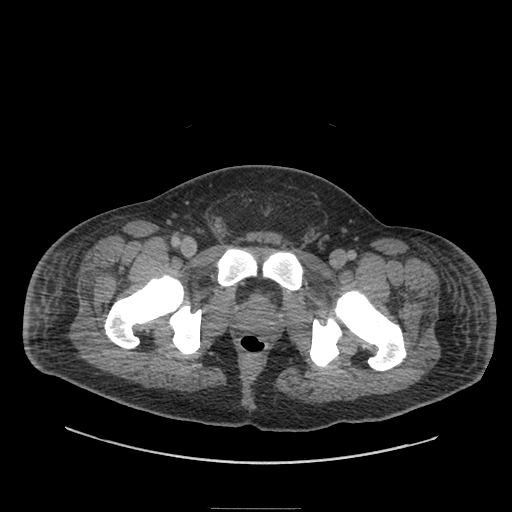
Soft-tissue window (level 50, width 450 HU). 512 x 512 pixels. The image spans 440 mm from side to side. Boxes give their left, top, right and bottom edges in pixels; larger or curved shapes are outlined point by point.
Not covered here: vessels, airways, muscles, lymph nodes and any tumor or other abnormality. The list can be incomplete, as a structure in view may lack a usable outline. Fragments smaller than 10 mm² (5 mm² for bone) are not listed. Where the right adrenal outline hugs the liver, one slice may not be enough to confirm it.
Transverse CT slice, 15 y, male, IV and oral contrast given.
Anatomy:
- Rectum: left=237, top=334, right=268, bottom=376
- Prostate: left=235, top=303, right=277, bottom=335
- Right proximal femur: outline (167, 275) (176, 278) (183, 287) (183, 297) (180, 303) (167, 313) (134, 323) (130, 329) (139, 342) (133, 347) (125, 348) (117, 344) (105, 330) (106, 319) (114, 304) (138, 292) (152, 278)
- Left proximal femur: outline (350, 291) (362, 294) (382, 316) (399, 327) (405, 356) (393, 367) (384, 370) (373, 368) (368, 363) (368, 359) (377, 354) (378, 346) (351, 330) (337, 315) (335, 311) (339, 298)
- Other bones: left=169, top=305, right=201, bottom=354; left=218, top=249, right=256, bottom=286; left=263, top=252, right=302, bottom=290; left=309, top=318, right=341, bottom=367
- Skin surface: outline (248, 164) (284, 166) (315, 174) (344, 190) (381, 222) (437, 234) (465, 252) (485, 276) (495, 304) (493, 348) (480, 377) (465, 389) (440, 401) (389, 419) (336, 423) (313, 431) (266, 431) (251, 425) (226, 427) (161, 417) (44, 373) (31, 363) (22, 339) (26, 291) (36, 265) (56, 240) (81, 222) (103, 212) (143, 202) (214, 170)